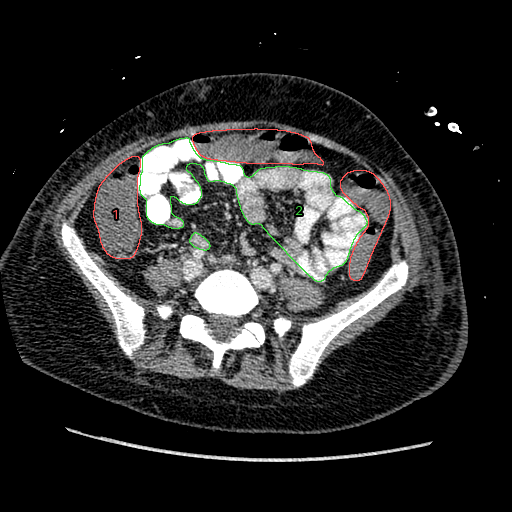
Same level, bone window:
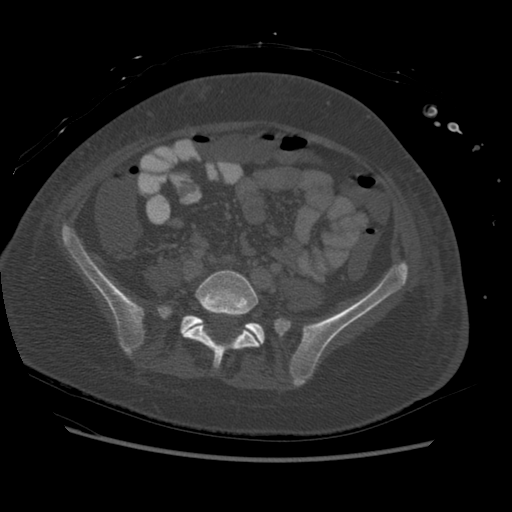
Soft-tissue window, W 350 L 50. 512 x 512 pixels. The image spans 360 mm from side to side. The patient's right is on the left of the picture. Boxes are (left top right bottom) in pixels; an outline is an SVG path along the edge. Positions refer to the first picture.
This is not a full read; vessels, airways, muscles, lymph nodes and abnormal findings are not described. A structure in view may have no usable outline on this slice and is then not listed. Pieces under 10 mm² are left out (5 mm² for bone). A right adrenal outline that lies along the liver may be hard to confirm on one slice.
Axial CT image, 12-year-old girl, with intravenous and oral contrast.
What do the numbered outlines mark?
1: large intestine
2: small intestine
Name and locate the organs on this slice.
| Organ or tissue | Where |
|---|---|
| Large intestine | outline M131 156H138L140 159L137 205L141 235L132 257L115 258L106 253L100 242L93 217L94 202L98 187L105 177L119 163Z; outline M254 128L286 130L308 137L314 152L323 164L246 163L210 159L200 155L192 141V136L199 132Z; outline M353 170H366L373 173L387 190L390 199L388 217L365 271L359 280L350 278L349 262L356 242L368 225V217L365 211L353 203L340 188L342 177Z |
| Small intestine | outline M185 137L189 138L201 158L240 165L248 177L260 168L275 166L327 174L335 194L360 211L367 221L353 240L346 261L330 270L323 280H314L260 224L246 220L236 189L231 184L208 181L203 168L195 163L188 164L186 169L200 186L198 201L185 204L170 197L171 212L183 221V226L171 228L151 222L146 216V200L139 190L142 156L158 144Z; (189 232 210 250) |
| Bones | outline M64 225L73 231L83 249L99 270L120 291L143 309L141 320L144 331L143 338L141 343L131 349L130 354L120 344L118 327L108 303L64 244L62 239V228Z; (158 306 171 318); outline M186 315H193L202 319L204 329L207 331V334L218 344L230 343L245 328V324L249 322L257 323L263 329V343L258 347H243L239 349L229 347L224 351L219 366L215 367L213 364L214 352L210 348L200 341L185 338L181 334L180 327L182 318Z; (195 270 257 315); (274 318 290 335); outline M401 262L407 266L404 284L340 330L321 352L311 374L304 379L303 383L295 385L290 366L292 356L301 343L303 327L336 314L355 303L367 295L394 265Z |
| Skin surface | outline M252 72L313 80L339 90L365 106L386 126L426 176L453 231L467 311V343L461 361L453 374L428 396L360 427L321 435L269 436L206 431L160 421L93 397L35 370L21 356L12 332L1 294V250L55 170L104 126L168 88L208 76Z |